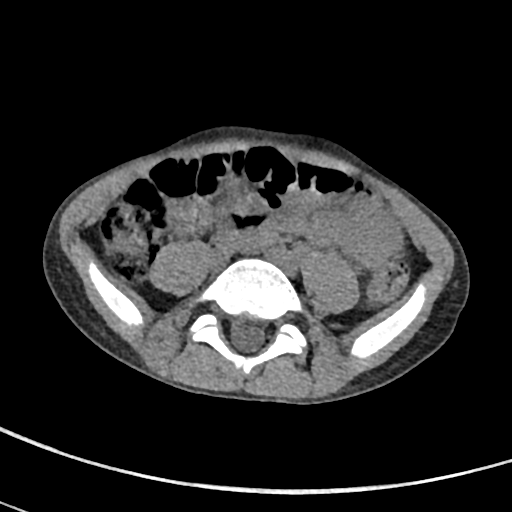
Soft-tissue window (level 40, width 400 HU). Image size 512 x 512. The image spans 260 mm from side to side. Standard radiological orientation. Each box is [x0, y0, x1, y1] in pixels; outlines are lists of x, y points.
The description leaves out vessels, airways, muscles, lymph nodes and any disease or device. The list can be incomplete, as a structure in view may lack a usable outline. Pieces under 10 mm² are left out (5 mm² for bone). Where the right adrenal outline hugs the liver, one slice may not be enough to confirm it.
Pediatric CT, axial slice, 8-year-old male.
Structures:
Small bowel: outline 255,145 272,145 300,160 337,168 367,181 382,194 399,219 408,239 406,255 386,260 366,277 343,255 326,247 301,245 288,240 254,253 241,254 217,239 171,239 167,200 156,184 141,172 169,156 228,151 with a hole 248,211 268,212 271,219 261,228 246,231 241,225 241,215; area 53.5 cm². The large bowel is at outline 139,175 149,179 165,199 169,234 153,258 149,277 141,284 129,284 110,273 98,235 97,220 109,203; [243, 213, 269, 229]; [365, 260, 411, 311]; area 19.6 cm². Bone at outline 91,263 117,290 135,306 141,316 140,323 129,324 120,318 110,308 92,281 89,271; outline 206,314 212,315 216,319 218,337 224,345 233,354 245,359 257,357 265,352 275,342 281,327 285,324 294,326 300,332 305,340 305,345 300,347 301,351 299,353 281,353 255,364 246,373 242,366 237,367 232,360 225,357 206,341 197,341 193,338 195,333 191,329 192,326 200,316; outline 242,260 260,260 276,267 295,292 300,308 288,309 274,318 264,318 251,314 247,310 229,313 215,299 202,297 224,271; outline 420,285 424,288 424,300 414,318 386,344 369,355 360,357 352,353 355,341 362,334 400,309 410,299. Body surface (skin) at outline 225,124 304,132 328,138 402,186 444,221 465,255 469,285 455,327 439,349 397,379 360,395 312,404 244,401 192,393 153,379 106,353 73,324 56,301 43,267 46,233 61,203 81,184 117,164 159,150 197,130.